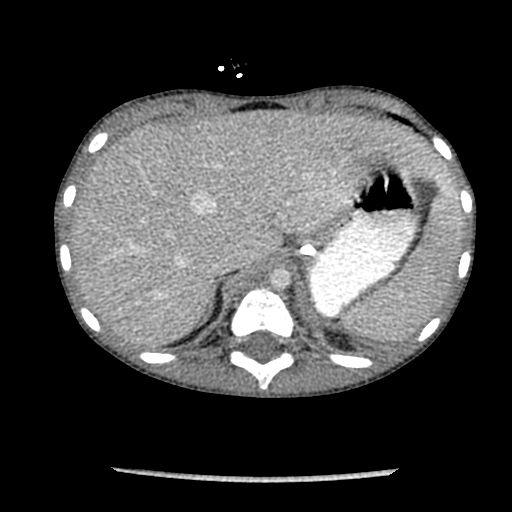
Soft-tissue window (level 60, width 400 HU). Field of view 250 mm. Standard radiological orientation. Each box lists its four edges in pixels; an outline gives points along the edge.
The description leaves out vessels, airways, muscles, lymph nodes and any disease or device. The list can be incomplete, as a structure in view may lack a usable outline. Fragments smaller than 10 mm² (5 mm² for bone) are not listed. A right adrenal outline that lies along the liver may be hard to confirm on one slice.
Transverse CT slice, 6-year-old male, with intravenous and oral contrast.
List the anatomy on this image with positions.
[{"structure": "liver", "location": ["outline (336, 108) (382, 114) (410, 128) (441, 158) (447, 171) (447, 187) (398, 161) (381, 160) (360, 177) (342, 207) (324, 225) (288, 236) (273, 255) (259, 265) (224, 273) (198, 321) (169, 343) (131, 343) (114, 333) (94, 313) (76, 276) (71, 229) (82, 177) (108, 146) (130, 131) (165, 117)"]},
{"structure": "spinal canal", "location": ["left=246, top=330, right=278, bottom=363"]},
{"structure": "stomach", "location": ["outline (388, 163) (397, 164) (433, 185) (420, 234) (409, 255) (389, 277) (339, 316) (327, 318) (314, 308) (289, 244) (333, 221) (351, 200) (367, 173)"]},
{"structure": "spleen", "location": ["outline (441, 189) (451, 191) (456, 198) (462, 219) (462, 238) (451, 287) (438, 310) (413, 336) (404, 340) (365, 340) (338, 328) (334, 324) (338, 319) (384, 286) (411, 258) (422, 237) (433, 200)"]},
{"structure": "skeleton", "location": ["left=60, top=245, right=70, bottom=270", "left=63, top=186, right=75, bottom=206", "left=81, top=308, right=99, bottom=330", "left=88, top=133, right=107, bottom=152", "left=140, top=352, right=173, bottom=363", "outline (233, 352) (241, 352) (245, 357) (252, 359) (259, 364) (266, 364) (272, 360) (279, 358) (284, 353) (289, 354) (293, 361) (289, 366) (277, 372) (271, 378) (267, 386) (265, 388) (262, 388) (260, 387) (261, 384) (259, 380) (251, 372) (241, 366) (234, 364) (231, 361) (231, 355)", "left=232, top=290, right=293, bottom=336", "left=331, top=354, right=370, bottom=368", "left=419, top=318, right=439, bottom=340", "left=434, top=138, right=451, bottom=159", "left=458, top=252, right=470, bottom=277", "left=460, top=191, right=471, bottom=212"]},
{"structure": "outer skin contour", "location": ["outline (338, 84) (376, 88) (408, 104) (447, 139) (471, 186) (475, 200) (475, 249) (471, 272) (451, 318) (435, 340) (396, 371) (360, 387) (328, 395) (275, 399) (221, 395) (173, 385) (137, 371) (103, 349) (78, 322) (64, 292) (54, 251) (56, 196) (64, 173) (86, 133) (117, 106) (166, 90) (197, 88) (233, 95) (282, 95)"]}]